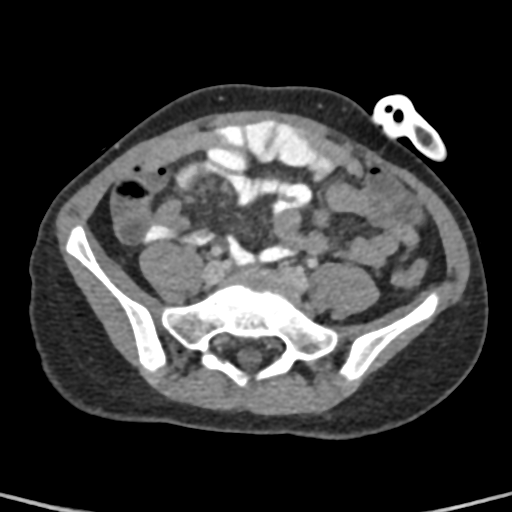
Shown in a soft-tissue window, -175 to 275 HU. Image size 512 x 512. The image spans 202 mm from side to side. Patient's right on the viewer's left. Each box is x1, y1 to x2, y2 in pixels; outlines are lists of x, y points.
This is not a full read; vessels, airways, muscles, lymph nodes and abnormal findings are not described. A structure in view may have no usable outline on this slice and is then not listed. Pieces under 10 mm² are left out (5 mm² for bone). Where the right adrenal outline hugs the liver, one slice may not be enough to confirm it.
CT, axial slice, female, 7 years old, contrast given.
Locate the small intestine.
Outline [261, 120, 288, 122, 345, 146, 362, 166, 361, 176, 352, 175, 339, 165, 315, 182, 311, 173, 302, 166, 278, 159, 262, 163, 248, 154, 250, 165, 243, 172, 245, 175, 270, 176, 303, 183, 310, 188, 311, 198, 300, 210, 299, 230, 302, 235, 307, 236, 313, 230, 311, 215, 324, 206, 328, 186, 342, 181, 358, 190, 364, 214, 340, 210, 331, 214, 329, 226, 321, 231, 336, 239, 339, 248, 344, 249, 351, 238, 371, 238, 390, 228, 412, 228, 419, 239, 409, 245, 400, 242, 397, 249, 386, 257, 386, 262, 376, 268, 347, 259, 338, 251, 301, 252, 270, 262, 239, 266, 217, 245, 195, 245, 177, 240, 129, 244, 118, 238, 111, 218, 111, 192, 119, 176, 134, 161, 170, 138].
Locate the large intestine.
Outline [370, 165, 379, 165, 385, 168, 414, 195, 425, 217, 422, 224, 380, 227, 371, 225, 368, 222, 362, 191, 366, 184, 366, 171]; x1=390 y1=258 x2=428 y2=289; x1=399 y1=245 x2=417 y2=261.
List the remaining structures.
Bones: outline [77, 227, 82, 229, 98, 266, 108, 280, 120, 292, 141, 305, 149, 313, 164, 355, 164, 362, 157, 368, 150, 370, 140, 361, 133, 328, 120, 301, 90, 269, 68, 251, 68, 240, 72, 231]; outline [230, 286, 243, 286, 255, 292, 281, 296, 312, 322, 332, 331, 336, 335, 334, 346, 313, 359, 296, 359, 282, 373, 262, 377, 261, 372, 284, 353, 285, 342, 277, 335, 237, 335, 223, 331, 209, 339, 206, 352, 233, 366, 245, 381, 240, 384, 225, 372, 206, 366, 203, 362, 205, 353, 186, 346, 164, 325, 162, 317, 169, 308, 191, 306]; outline [431, 295, 434, 295, 437, 301, 433, 312, 428, 317, 406, 328, 390, 340, 358, 377, 350, 379, 343, 374, 342, 368, 349, 357, 354, 342, 359, 337, 400, 320]
Skin surface: outline [218, 84, 313, 86, 341, 94, 355, 102, 387, 134, 440, 177, 467, 215, 483, 254, 489, 290, 487, 335, 475, 364, 465, 378, 440, 403, 414, 421, 378, 435, 345, 441, 128, 423, 97, 417, 75, 407, 46, 376, 30, 331, 28, 294, 32, 248, 48, 207, 85, 166, 139, 122, 189, 92]